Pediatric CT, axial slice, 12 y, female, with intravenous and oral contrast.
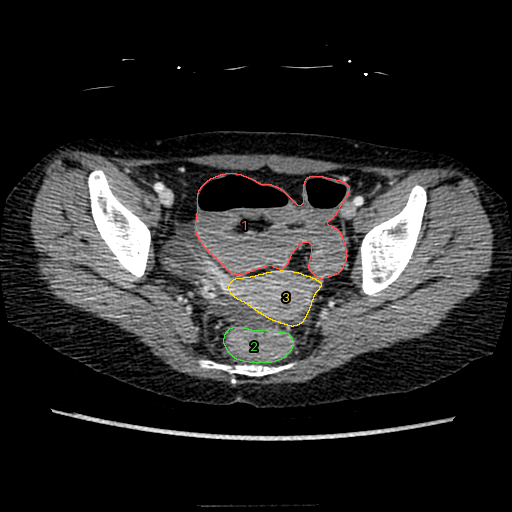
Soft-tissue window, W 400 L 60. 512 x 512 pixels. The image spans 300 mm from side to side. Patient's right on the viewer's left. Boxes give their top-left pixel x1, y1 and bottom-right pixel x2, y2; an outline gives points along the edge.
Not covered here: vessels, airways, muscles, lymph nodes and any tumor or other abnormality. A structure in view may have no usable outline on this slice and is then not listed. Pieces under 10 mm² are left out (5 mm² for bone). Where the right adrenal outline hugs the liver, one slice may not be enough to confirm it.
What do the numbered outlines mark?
1: large intestine
2: rectum
3: uterus and cervix
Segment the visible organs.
[{"structure": "large intestine", "location": ["outline [225, 173, 241, 174, 261, 184, 276, 186, 298, 205, 303, 202, 303, 184, 309, 176, 323, 176, 346, 183, 348, 194, 327, 222, 340, 232, 345, 244, 346, 260, 342, 269, 328, 277, 316, 277, 308, 268, 311, 254, 308, 242, 299, 244, 281, 269, 267, 265, 242, 274, 233, 274, 226, 269, 203, 246, 195, 231, 198, 190, 210, 178]"], "area": "41.9 cm²"},
{"structure": "rectum", "location": ["x1=223 y1=327 x2=293 y2=362"], "area": "7.0 cm²"},
{"structure": "uterus and cervix", "location": ["outline [280, 270, 298, 272, 315, 278, 321, 283, 305, 318, 297, 325, 287, 325, 266, 317, 234, 297, 228, 289, 229, 283, 235, 278]"], "area": "12.0 cm²"},
{"structure": "bones", "location": ["outline [97, 170, 105, 176, 115, 198, 149, 231, 149, 249, 145, 268, 140, 276, 134, 275, 121, 265, 96, 226, 92, 214, 88, 179]", "outline [203, 361, 209, 361, 213, 364, 230, 366, 233, 370, 237, 366, 258, 366, 262, 368, 284, 367, 271, 373, 262, 375, 249, 375, 236, 372, 231, 373, 217, 367, 204, 367, 202, 365]", "x1=287 y1=363 x2=293 y2=368", "outline [417, 186, 421, 187, 425, 193, 425, 206, 411, 256, 392, 282, 377, 293, 369, 294, 362, 286, 362, 242, 372, 229, 397, 215, 405, 207, 412, 190]"]},
{"structure": "skin surface", "location": ["outline [214, 130, 339, 136, 386, 147, 435, 152, 466, 166, 499, 195, 510, 211, 510, 299, 491, 350, 456, 373, 414, 391, 312, 407, 268, 409, 246, 404, 185, 403, 143, 391, 55, 351, 12, 321, 1, 300, 1, 211, 14, 187, 31, 168, 56, 148, 76, 140, 119, 138, 155, 141]"]}]